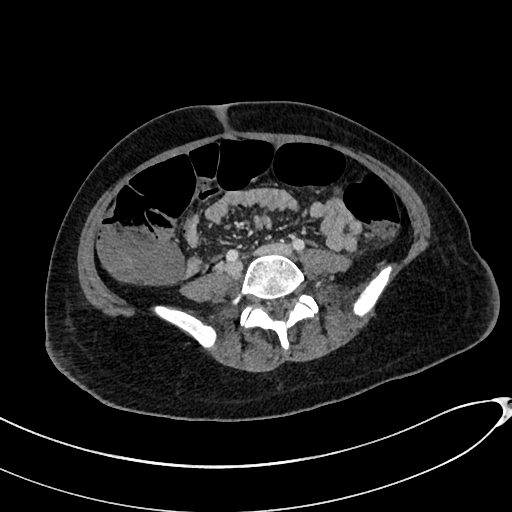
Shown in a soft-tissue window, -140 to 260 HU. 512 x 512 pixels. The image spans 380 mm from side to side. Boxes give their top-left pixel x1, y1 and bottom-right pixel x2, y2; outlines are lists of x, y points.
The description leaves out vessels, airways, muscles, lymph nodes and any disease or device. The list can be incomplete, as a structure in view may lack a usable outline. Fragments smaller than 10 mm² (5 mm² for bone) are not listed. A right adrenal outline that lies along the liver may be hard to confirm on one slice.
Axial CT, girl, 15 years old, with contrast.
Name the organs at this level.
Large intestine and small intestine.
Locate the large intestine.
Outline [180, 152, 187, 153, 198, 182, 190, 205, 177, 221, 152, 208, 145, 209, 143, 213, 162, 237, 173, 241, 179, 248, 183, 259, 182, 273, 170, 285, 119, 279, 98, 255, 96, 241, 100, 222, 121, 187, 133, 174]; outline [228, 137, 264, 139, 272, 142, 275, 148, 290, 141, 331, 146, 345, 154, 347, 167, 344, 174, 331, 185, 310, 188, 280, 183, 273, 177, 270, 165, 251, 186, 225, 191, 220, 189, 216, 181, 216, 172, 220, 140]; outline [369, 170, 378, 174, 389, 185, 398, 203, 401, 220, 400, 228, 393, 237, 388, 239, 380, 239, 374, 236, 353, 217, 341, 199, 344, 186, 352, 180, 360, 180].
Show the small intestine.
Outline [148, 209, 159, 212, 177, 224, 175, 233, 171, 237, 168, 238, 163, 236, 149, 222, 145, 215, 145, 211]; x1=182 y1=212 x2=200 y2=249; x1=182 y1=255 x2=203 y2=280; outline [215, 141, 218, 143, 218, 160, 213, 178, 217, 188, 221, 193, 218, 193, 208, 198, 202, 203, 198, 203, 196, 200, 196, 196, 200, 181, 198, 179, 192, 159, 187, 150]; outline [260, 187, 273, 187, 287, 190, 298, 203, 300, 207, 299, 210, 275, 211, 249, 205, 231, 205, 228, 209, 227, 215, 218, 225, 211, 222, 204, 215, 205, 210, 226, 192]; x1=252 y1=213 x2=271 y2=231; outline [335, 188, 340, 190, 339, 200, 344, 208, 362, 228, 357, 248, 352, 252, 332, 250, 325, 246, 324, 242, 326, 237, 320, 233, 319, 230, 323, 219, 321, 217, 311, 217, 309, 215, 310, 204, 316, 200, 325, 202, 331, 197].
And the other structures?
- Bones: outline [158, 306, 164, 307, 169, 310, 183, 312, 195, 318, 204, 326, 210, 327, 215, 333, 215, 339, 213, 343, 210, 346, 204, 346, 188, 331, 162, 317, 156, 311, 156, 308]; outline [302, 295, 310, 296, 313, 299, 317, 306, 317, 311, 311, 317, 302, 318, 286, 329, 288, 344, 286, 349, 282, 346, 278, 334, 273, 329, 264, 328, 258, 325, 246, 327, 240, 323, 241, 314, 247, 307, 252, 310, 256, 308, 261, 309, 273, 321, 286, 322, 289, 318, 290, 313, 299, 301, 300, 296]; x1=242 y1=255 x2=303 y2=298; outline [388, 267, 390, 268, 390, 270, 387, 277, 387, 281, 373, 305, 361, 315, 356, 313, 354, 311, 354, 305, 356, 302, 370, 283, 378, 276, 382, 270]
- Skin surface: outline [274, 100, 324, 108, 368, 128, 406, 152, 443, 185, 463, 214, 471, 241, 495, 280, 499, 309, 492, 329, 475, 345, 423, 371, 382, 383, 341, 401, 284, 417, 251, 421, 190, 421, 144, 415, 106, 405, 65, 376, 46, 348, 44, 302, 48, 269, 60, 226, 76, 193, 111, 148, 162, 114, 188, 106]